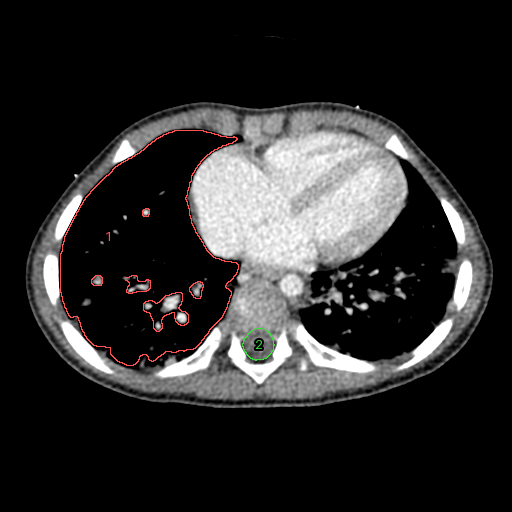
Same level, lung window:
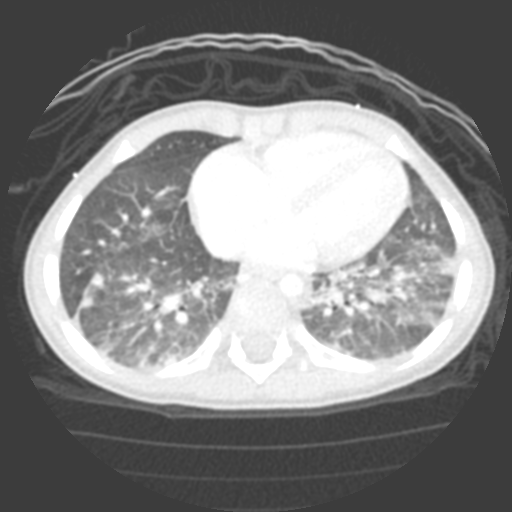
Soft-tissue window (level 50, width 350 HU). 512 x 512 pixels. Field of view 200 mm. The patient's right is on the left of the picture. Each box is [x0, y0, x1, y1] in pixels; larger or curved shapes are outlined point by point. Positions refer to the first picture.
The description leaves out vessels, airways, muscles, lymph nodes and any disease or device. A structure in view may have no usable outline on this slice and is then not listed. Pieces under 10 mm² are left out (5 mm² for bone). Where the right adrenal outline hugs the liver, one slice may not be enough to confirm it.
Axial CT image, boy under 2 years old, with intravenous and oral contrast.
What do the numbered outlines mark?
1: right lung
2: spinal canal
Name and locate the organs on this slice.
- Spinal canal: [242, 328, 274, 360]
- Right lung: outline 174,130 203,130 237,138 215,149 200,162 191,176 185,198 191,222 206,249 216,258 236,262 238,269 225,286 231,295 222,317 195,348 166,351 153,361 143,354 135,364 126,365 110,354 109,347 93,345 84,335 78,318 68,315 60,292 60,253 64,236 90,191 115,166 156,138 with a hole 132,275 138,281 149,280 150,287 145,291 127,292 129,282 125,278 with a hole 198,281 203,286 200,297 196,298 189,288 with a hole 176,292 182,294 178,308 188,315 188,321 179,324 171,312 162,317 162,327 157,331 143,304 149,300 157,303
- Left lung: outline 404,164 418,173 447,219 455,240 455,251 443,260 440,271 450,275 453,283 443,304 442,315 432,322 432,329 416,345 389,357 358,357 336,341 316,338 304,324 302,311 319,306 325,316 329,316 334,307 350,317 355,310 365,312 370,306 366,301 357,299 355,290 356,280 364,277 369,278 364,293 374,302 385,303 393,297 406,297 404,282 416,275 413,270 396,266 389,279 379,279 380,270 377,267 367,268 362,261 409,203
- Heart: outline 320,130 366,139 386,151 398,164 405,182 404,201 384,232 368,248 350,259 307,268 278,268 260,261 213,254 200,233 192,199 192,181 200,165 223,148 236,148 259,157 286,136
- Esophagus: [246, 262, 276, 282]
- Skeleton: [43, 255, 58, 303]; [55, 195, 81, 239]; outline 64,322 67,322 78,332 111,372 103,371 92,365 73,348 68,341 62,328 62,324; [114, 140, 134, 161]; outline 216,328 220,333 220,337 218,340 218,344 212,352 209,361 205,367 181,375 162,376 158,374 168,366 174,363 178,363 193,355; outline 283,332 287,344 291,350 291,353 285,357 283,361 259,383 238,366 228,354 232,344 232,339 233,337 235,337 238,339 240,347 245,355 245,362 253,365 262,365 269,363 274,359 273,353 277,345 277,340; outline 300,325 319,344 340,354 365,362 371,365 373,368 369,371 357,372 317,365 312,361 308,351 296,337 297,328; [386, 136, 407, 157]; outline 447,320 451,321 450,328 445,337 437,346 419,361 407,367 400,368 402,365 414,357 414,351 439,325; [442, 199, 464, 243]; [454, 261, 472, 308]
- Outer skin contour: outline 313,101 356,106 394,122 446,178 472,213 491,258 492,284 483,314 464,345 433,371 403,385 358,399 308,407 217,408 148,401 100,385 68,364 36,321 27,294 26,265 32,242 43,221 85,168 125,129 167,109 206,102 262,107